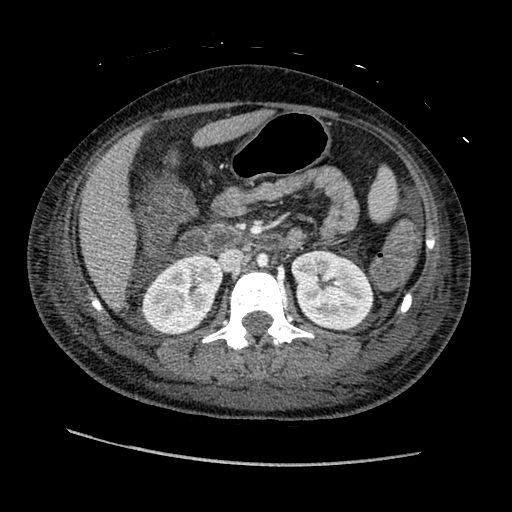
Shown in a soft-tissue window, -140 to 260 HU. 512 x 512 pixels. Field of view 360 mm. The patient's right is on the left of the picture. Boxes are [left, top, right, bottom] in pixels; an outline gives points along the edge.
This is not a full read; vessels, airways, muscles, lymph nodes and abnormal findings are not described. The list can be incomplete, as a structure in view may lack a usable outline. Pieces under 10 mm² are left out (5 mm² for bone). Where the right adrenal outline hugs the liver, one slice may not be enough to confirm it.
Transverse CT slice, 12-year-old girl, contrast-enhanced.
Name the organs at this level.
Spinal canal, liver, gallbladder, spleen, stomach, duodenum, small intestine, large intestine, right kidney and left kidney.
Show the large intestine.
Outline 159,171 186,183 193,196 196,211 177,228 170,245 152,248 140,236 135,211 141,187; outline 405,221 412,221 420,227 421,245 405,283 394,291 384,291 372,280 369,265 373,258 384,249 393,228.
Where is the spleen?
Outline 382,164 386,164 391,170 398,186 398,196 392,216 386,221 378,223 370,215 368,210 368,199 376,178 377,170.
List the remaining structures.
- Spinal canal: outline 254,311 265,312 271,318 270,326 262,334 250,333 242,322 242,319 246,315
- Liver: outline 137,127 145,132 127,173 127,196 136,239 126,284 128,305 119,312 102,295 86,264 78,234 78,206 84,186 99,161 119,138; outline 260,110 269,110 273,112 250,129 235,137 206,146 197,145 194,142 194,136 196,132 205,126 232,116
- Gallbladder: outline 172,149 177,150 180,155 179,162 174,170 169,168 166,162 167,155 169,151
- Stomach: outline 287,112 308,113 321,121 328,135 324,152 311,164 291,173 278,174 266,171 248,178 236,174 232,166 235,154 267,122
- Duodenum: outline 195,228 210,228 218,231 231,231 247,235 280,233 285,236 286,246 282,250 230,248 213,251 204,255 186,255 179,247 179,238 184,232
- Small intestine: outline 326,165 337,168 345,175 357,199 357,225 348,235 335,239 322,235 322,224 332,205 327,195 317,188 303,189 281,199 262,202 242,215 219,215 210,208 211,202 231,186 250,188; outline 294,228 299,228 305,233 306,236 303,244 298,247 293,247 288,242 288,234
- Right kidney: outline 191,256 211,258 221,269 221,281 213,302 203,319 191,329 176,333 155,329 143,313 144,296 166,268 182,258
- Left kidney: outline 316,250 349,259 365,274 371,286 371,306 353,327 323,327 307,318 298,306 297,284 291,265 300,254
- Skeleton: [92, 300, 100, 309]; outline 252,272 266,273 278,281 284,317 294,327 312,334 312,337 296,337 289,342 276,342 276,339 267,331 273,322 271,315 264,310 253,310 242,318 241,322 246,330 244,336 246,344 244,346 234,348 228,345 224,338 202,341 205,337 223,328 224,322 227,323 230,320 232,293 241,277; [401, 294, 411, 311]; [426, 239, 434, 247]
- Outer skin contour: outline 232,64 289,68 330,80 363,96 395,118 425,145 444,170 457,195 471,255 469,290 461,317 429,368 404,391 375,407 337,419 270,421 216,419 147,405 119,395 90,377 61,349 38,315 28,281 28,236 38,202 64,159 98,125 143,94 191,72